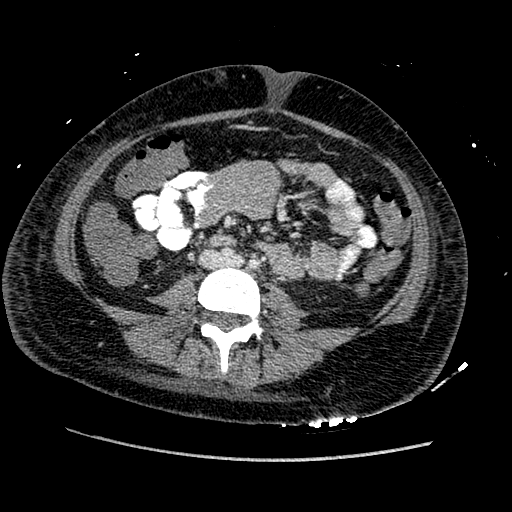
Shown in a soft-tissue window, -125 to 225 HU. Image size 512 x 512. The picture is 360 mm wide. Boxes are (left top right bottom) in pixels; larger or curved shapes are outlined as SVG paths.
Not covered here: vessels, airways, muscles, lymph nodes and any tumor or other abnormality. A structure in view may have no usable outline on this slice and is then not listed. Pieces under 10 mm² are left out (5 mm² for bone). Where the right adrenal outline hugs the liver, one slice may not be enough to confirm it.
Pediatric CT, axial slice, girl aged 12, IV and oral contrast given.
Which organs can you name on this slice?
Large intestine and small intestine.
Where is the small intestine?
Outline M280 158L323 161L352 187L364 211L363 221L375 230V245L370 249L364 248L357 255L343 280L335 282L312 276L281 279L273 273L268 256L251 245L258 238L265 242H283L297 254L305 256L313 242H325L334 247L346 243L343 236L332 232L323 194L307 185L284 187L277 196L275 210L270 217L253 219L231 210L214 224L192 234L180 249L166 247L155 234L140 228L135 222L132 208L135 197L143 194L157 196L180 173H211L242 160L273 162Z; (209 232 237 247).
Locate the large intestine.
Outline M101 200L109 202L125 222L149 233L158 244L156 255L140 260L137 279L129 286L118 287L110 284L92 262L84 247L83 227L86 213L94 203Z; outline M167 130H180L183 133L184 151L189 159V165L173 173L159 187L140 192L129 199L117 195L112 189V184L120 169L146 141Z; outline M381 187L391 189L411 208L410 237L405 254L394 271L369 296L359 297L352 289L353 281L378 247L381 239L378 219L372 203L374 193Z.
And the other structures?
- Bones: outline M228 267L246 273L256 283L260 307L255 319L261 331L259 337L252 333L246 341H235L230 346L227 369L222 371L219 348L211 337L202 334V326L208 323L227 333L243 327L253 320L247 314L206 308L199 302L198 292L202 282L210 274Z
- Skin surface: outline M230 64H257L283 72H309L353 88L405 131L440 179L463 231L467 253V293L444 374L430 390L387 411L340 425L307 427L300 424L284 428L267 424L238 425L171 415L99 393L41 367L18 346L1 295V265L26 207L50 170L85 134L133 98L184 74Z